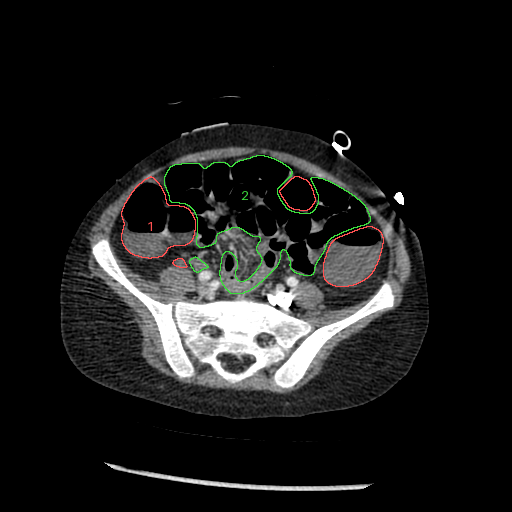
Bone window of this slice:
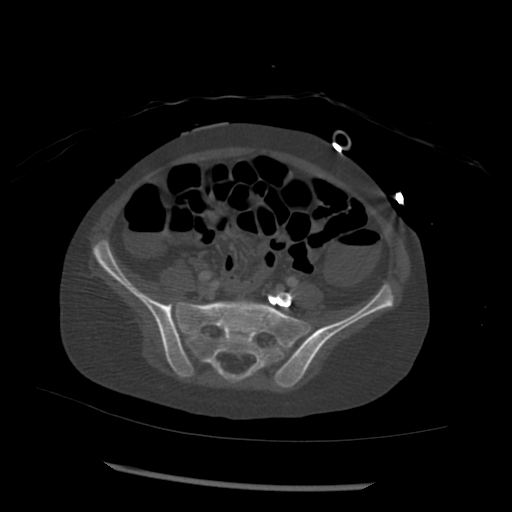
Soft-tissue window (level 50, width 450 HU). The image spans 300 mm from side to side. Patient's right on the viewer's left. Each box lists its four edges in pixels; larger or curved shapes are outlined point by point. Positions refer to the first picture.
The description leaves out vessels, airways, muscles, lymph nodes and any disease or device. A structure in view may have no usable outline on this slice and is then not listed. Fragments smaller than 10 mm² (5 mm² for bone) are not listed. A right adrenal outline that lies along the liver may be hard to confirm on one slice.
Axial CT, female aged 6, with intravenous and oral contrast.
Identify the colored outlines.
1: large intestine
2: small intestine
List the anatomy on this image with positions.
Large intestine: outline (150, 176) (161, 186) (169, 205) (184, 206) (190, 210) (195, 219) (195, 230) (189, 243) (171, 246) (162, 256) (148, 258) (130, 253) (123, 245) (121, 233) (124, 223) (121, 211) (134, 188); left=172, top=258, right=187, bottom=267; left=279, top=176, right=315, bottom=210; outline (366, 226) (378, 229) (383, 237) (381, 252) (374, 270) (367, 278) (353, 285) (335, 286) (328, 283) (323, 276) (323, 262) (330, 243) (339, 236); about 27.4 cm² on this slice
Small intestine: outline (256, 155) (274, 158) (291, 169) (291, 175) (277, 189) (288, 209) (309, 213) (315, 208) (318, 195) (310, 178) (318, 177) (359, 199) (367, 208) (370, 221) (332, 237) (313, 274) (294, 272) (283, 249) (277, 266) (261, 282) (243, 293) (230, 293) (220, 280) (222, 254) (229, 251) (235, 256) (235, 276) (243, 281) (261, 262) (256, 250) (260, 238) (232, 227) (218, 233) (215, 243) (199, 247) (196, 244) (196, 215) (188, 205) (169, 200) (164, 176) (174, 164) (199, 163) (205, 168) (213, 162) (225, 162) (231, 166); left=189, top=256, right=208, bottom=272; about 49.6 cm² on this slice
Skeleton: outline (102, 240) (107, 242) (118, 267) (134, 287) (153, 300) (172, 305) (172, 319) (179, 334) (182, 348) (193, 369) (190, 375) (180, 376) (166, 359) (157, 323) (147, 306) (110, 275) (97, 261) (93, 248); outline (242, 300) (267, 304) (307, 323) (310, 330) (290, 347) (282, 348) (283, 356) (277, 356) (280, 359) (270, 361) (251, 375) (232, 381) (220, 375) (210, 363) (201, 360) (213, 353) (219, 343) (217, 340) (224, 336) (223, 329) (211, 323) (202, 325) (199, 333) (210, 339) (205, 341) (205, 349) (196, 354) (186, 342) (189, 335) (178, 326) (175, 311) (178, 302) (209, 306) with a hole (261, 331) (272, 333) (277, 344) (268, 349) (260, 348) (253, 337) with a hole (221, 351) (251, 353) (256, 357) (256, 362) (242, 374) (230, 374) (215, 359); outline (384, 284) (389, 286) (393, 296) (393, 304) (390, 307) (372, 312) (335, 333) (322, 345) (303, 375) (293, 385) (283, 387) (276, 383) (274, 378) (276, 372) (308, 336) (321, 327) (354, 314) (370, 301)
Outer skin contour: outline (210, 124) (257, 124) (303, 132) (326, 140) (375, 183) (415, 235) (427, 283) (427, 328) (411, 366) (378, 397) (354, 407) (310, 415) (233, 419) (193, 413) (111, 389) (87, 377) (70, 359) (60, 329) (60, 284) (66, 254) (80, 223) (110, 187) (141, 160) (175, 138)